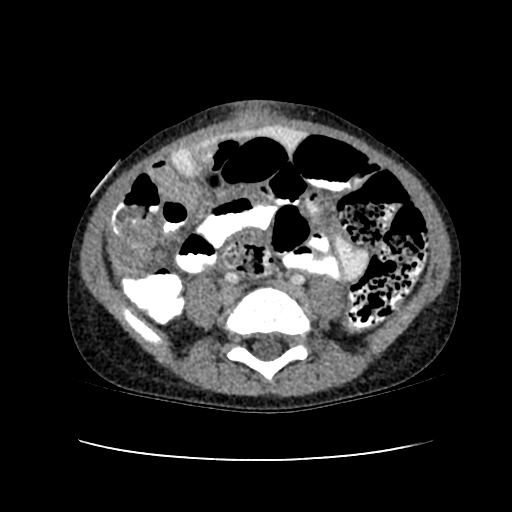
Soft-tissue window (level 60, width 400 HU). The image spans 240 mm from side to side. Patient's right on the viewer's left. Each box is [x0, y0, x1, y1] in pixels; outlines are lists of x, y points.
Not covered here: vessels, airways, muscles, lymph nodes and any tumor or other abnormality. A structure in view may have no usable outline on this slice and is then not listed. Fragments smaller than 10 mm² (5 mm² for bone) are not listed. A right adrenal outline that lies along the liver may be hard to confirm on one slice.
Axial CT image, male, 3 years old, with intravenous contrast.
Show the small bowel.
Outline 271,123 346,139 384,164 339,193 329,207 331,218 343,236 353,246 367,252 367,261 352,280 343,282 288,268 263,237 252,233 226,240 217,251 216,262 200,273 188,273 166,261 157,261 147,268 123,262 122,251 130,231 139,224 151,224 163,205 160,183 148,169 153,160 213,134.
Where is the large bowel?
Outline 143,170 150,173 158,185 161,204 151,220 136,224 127,233 120,259 125,265 143,271 165,264 179,276 186,305 173,321 164,326 145,317 130,303 112,273 107,253 105,227 108,214 127,182; [218, 235, 278, 279]; outline 385,167 400,177 426,217 429,227 427,260 411,291 384,322 361,335 348,336 341,327 347,286 365,269 369,253 345,235 332,213 332,205 339,196.
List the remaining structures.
- Bone: [124, 310, 159, 342]; outline 263,289 276,290 291,298 307,318 309,328 302,334 287,334 280,331 258,331 241,334 231,330 227,326 230,314 243,299; outline 299,345 301,345 307,352 305,358 290,360 282,366 270,379 268,379 260,372 250,367 244,362 238,360 231,360 227,356 228,352 233,348 240,347 244,348 254,357 261,361 272,361 281,356 289,349
- Body surface (skin): outline 241,100 299,103 339,116 409,163 443,203 459,246 459,301 445,344 415,376 387,391 362,399 301,411 250,413 197,407 128,393 98,375 81,355 68,316 68,265 76,228 96,186 115,164 162,130 207,108